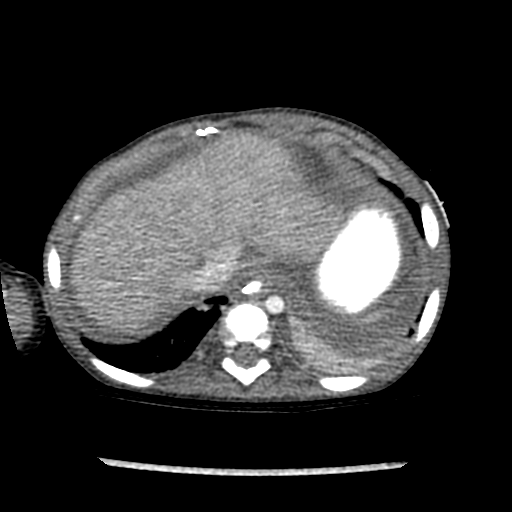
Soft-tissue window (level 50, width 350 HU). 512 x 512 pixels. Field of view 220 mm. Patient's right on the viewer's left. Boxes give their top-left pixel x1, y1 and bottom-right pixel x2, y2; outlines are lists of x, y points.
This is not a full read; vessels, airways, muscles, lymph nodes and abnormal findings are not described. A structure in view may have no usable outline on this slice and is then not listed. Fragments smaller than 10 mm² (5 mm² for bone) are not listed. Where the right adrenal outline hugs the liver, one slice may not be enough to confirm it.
Transverse CT slice, boy aged 2, IV and oral contrast given.
On this slice:
[{"structure": "liver", "location": ["outline [246, 128, 261, 130, 281, 141, 294, 156, 304, 178, 342, 208, 342, 221, 331, 237, 317, 253, 298, 261, 262, 249, 244, 237, 216, 247, 200, 247, 199, 267, 188, 289, 160, 319, 131, 333, 115, 333, 94, 327, 73, 299, 70, 261, 76, 240, 100, 201, 109, 192, 151, 177, 220, 136]"]},
{"structure": "right lung", "location": ["outline [189, 311, 199, 314, 214, 311, 217, 315, 188, 355, 180, 358, 171, 367, 149, 371, 136, 369, 131, 371, 104, 360, 90, 346, 93, 343, 122, 348, 150, 342]"]},
{"structure": "vertebral canal", "location": ["x1=234 y1=343 x2=258 y2=367"]},
{"structure": "esophagus", "location": ["x1=241 y1=279 x2=263 y2=294"]},
{"structure": "stomach", "location": ["outline [371, 200, 387, 205, 400, 223, 404, 245, 403, 270, 389, 294, 371, 309, 359, 314, 330, 311, 314, 297, 310, 286, 312, 270, 349, 212, 356, 205]"]},
{"structure": "spleen", "location": ["outline [400, 294, 404, 295, 404, 300, 395, 310, 383, 320, 370, 324, 356, 324, 354, 322, 355, 319]"]},
{"structure": "left lung", "location": ["x1=408 y1=203 x2=419 y2=224"]},
{"structure": "bone", "location": ["x1=48 y1=249 x2=60 y2=287", "outline [93, 360, 98, 360, 120, 370, 129, 372, 146, 380, 150, 380, 151, 383, 145, 386, 138, 386, 120, 381, 99, 369]", "outline [226, 358, 229, 358, 238, 367, 244, 369, 254, 367, 259, 361, 263, 359, 268, 363, 269, 367, 255, 377, 252, 381, 245, 384, 225, 369, 223, 366, 223, 361]", "x1=226 y1=304 x2=269 y2=348", "x1=321 y1=376 x2=365 y2=391", "x1=417 y1=290 x2=438 y2=340", "x1=422 y1=205 x2=438 y2=246"]},
{"structure": "body surface (skin)", "location": ["outline [270, 106, 315, 110, 364, 128, 413, 168, 441, 203, 451, 250, 445, 301, 423, 352, 392, 387, 367, 400, 154, 399, 106, 385, 90, 376, 60, 344, 49, 323, 38, 347, 28, 355, 20, 353, 4, 300, 1, 260, 40, 282, 43, 279, 42, 251, 48, 231, 70, 191, 91, 166, 149, 130, 169, 122, 212, 112]"]}]